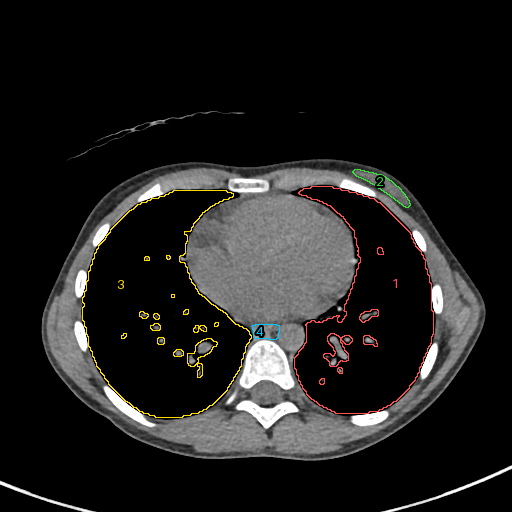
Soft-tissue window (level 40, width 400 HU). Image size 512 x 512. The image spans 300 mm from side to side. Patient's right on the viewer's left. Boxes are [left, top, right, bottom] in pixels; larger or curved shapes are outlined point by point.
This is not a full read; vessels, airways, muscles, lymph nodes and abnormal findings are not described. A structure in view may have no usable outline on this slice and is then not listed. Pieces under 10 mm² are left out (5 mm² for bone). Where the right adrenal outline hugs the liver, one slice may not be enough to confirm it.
Axial CT image, girl, 14 years old.
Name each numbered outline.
1: left lung
2: left breast
3: right lung
4: esophagus
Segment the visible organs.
| Structure | Location |
|---|---|
| Right lung | outline 173,190 226,190 233,193 232,197 203,212 191,230 184,232 187,235 185,253 179,260 185,263 198,292 236,324 246,328 251,338 239,370 227,390 212,405 182,417 155,417 125,401 96,366 82,320 82,297 94,253 110,229 137,204 with a hole 207,338 215,341 216,345 198,357 193,366 189,365 187,354 193,353 195,346; area 84.5 cm² |
| Heart | outline 266,193 290,194 315,202 333,212 351,235 354,260 351,282 333,305 314,317 288,322 242,321 200,289 188,266 188,239 208,211 235,198; area 60.2 cm² |
| Esophagus | outline 255,324 279,325 278,337 276,339 254,338 251,326; area 1.4 cm² |
| Vertebral canal | outline 262,380 272,381 279,386 281,390 281,398 278,403 272,405 263,405 257,403 253,399 252,389 257,383 |
| Left lung | outline 311,186 332,186 374,198 410,232 425,259 431,283 431,343 409,388 396,401 378,411 335,413 319,405 306,394 294,368 294,357 306,341 305,324 311,320 321,322 336,315 339,315 337,320 340,322 346,314 344,304 360,261 354,231 343,217 329,205 298,193 with a hole 372,309 376,309 378,314 363,322 360,315 with a hole 331,333 340,338 348,354 347,360 340,360 335,366 331,366 323,356 335,353 327,340 with a hole 365,335 374,339 377,345 365,344; area 65.1 cm² |
| Left breast | outline 354,169 360,169 385,176 401,189 409,200 410,205 408,207 403,206 373,184 356,176 352,172; area 2.6 cm² |
| Bone | [74, 322, 87, 350]; [75, 270, 85, 296]; [93, 224, 108, 245]; outline 105,387 108,387 124,402 141,414 148,422 153,425 145,425 120,410 107,396 104,389; [138, 184, 161, 200]; [227, 395, 233, 403]; outline 233,178 254,180 261,179 266,182 267,187 266,189 261,191 232,190 228,185 230,180; outline 245,400 250,401 261,408 273,408 281,403 290,402 296,407 297,410 285,413 268,427 264,427 251,413 244,409 237,408 237,405; outline 261,340 273,342 284,353 289,368 289,375 293,381 293,385 291,387 285,389 270,379 261,379 250,387 244,387 241,385 240,379 244,372 248,352 254,344; [340, 180, 374, 195]; outline 382,411 386,412 387,416 375,424 358,425 352,421 354,416 372,414; [413, 231, 426, 250]; outline 433,344 437,346 436,356 431,369 423,378 421,375 422,366; [432, 285, 442, 312] |
| Body surface (skin) | outline 320,158 372,166 403,184 422,206 483,301 483,325 471,351 445,389 421,413 384,439 354,453 331,459 208,459 181,455 144,443 90,408 70,390 53,368 44,349 42,315 82,226 108,192 141,172 168,164 207,162 263,166 |